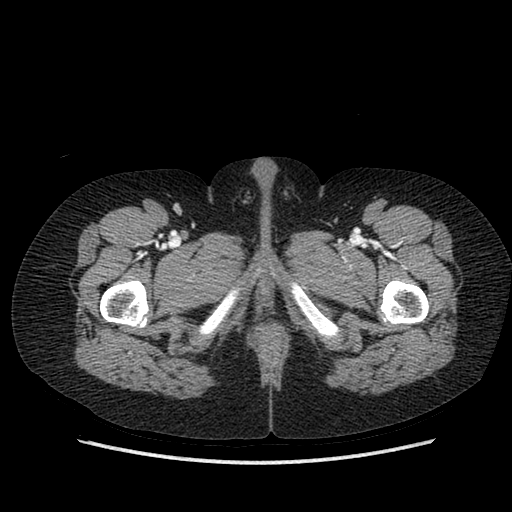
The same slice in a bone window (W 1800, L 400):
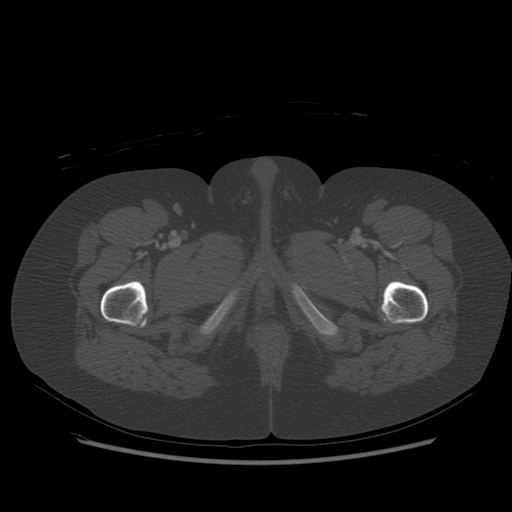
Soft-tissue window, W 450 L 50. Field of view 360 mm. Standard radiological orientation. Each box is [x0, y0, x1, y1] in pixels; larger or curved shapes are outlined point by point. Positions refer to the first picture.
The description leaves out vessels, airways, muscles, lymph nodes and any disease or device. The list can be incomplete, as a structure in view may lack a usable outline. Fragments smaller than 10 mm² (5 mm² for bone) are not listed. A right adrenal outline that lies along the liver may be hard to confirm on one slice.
Axial CT image, boy, 13 years old, with intravenous and oral contrast.
On this slice:
Right proximal femur: [100, 280, 148, 327]. Left proximal femur: [380, 281, 428, 323]. Other bones at outline 230,294 233,294 233,301 225,314 211,331 208,333 204,333 201,330 203,325; outline 295,285 300,287 315,307 336,326 337,330 334,334 323,334 319,332 312,324 294,296 292,291. The skin surface is at outline 263,156 297,160 322,178 353,168 418,172 452,186 480,210 510,253 511,271 510,294 501,326 487,363 473,385 428,413 365,433 309,440 266,437 207,441 136,431 113,424 57,392 28,367 12,329 14,284 30,244 62,202 86,184 113,174 173,168 209,178 232,162.